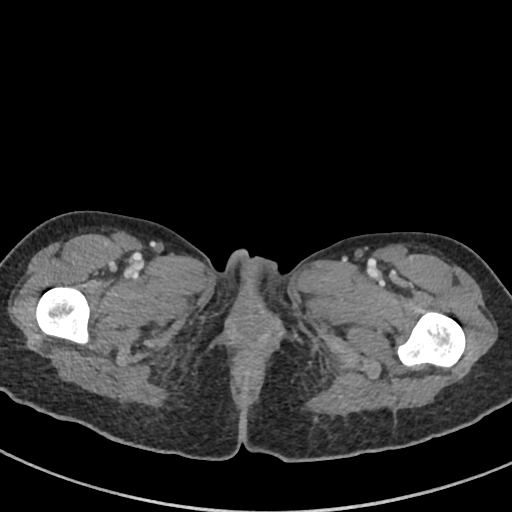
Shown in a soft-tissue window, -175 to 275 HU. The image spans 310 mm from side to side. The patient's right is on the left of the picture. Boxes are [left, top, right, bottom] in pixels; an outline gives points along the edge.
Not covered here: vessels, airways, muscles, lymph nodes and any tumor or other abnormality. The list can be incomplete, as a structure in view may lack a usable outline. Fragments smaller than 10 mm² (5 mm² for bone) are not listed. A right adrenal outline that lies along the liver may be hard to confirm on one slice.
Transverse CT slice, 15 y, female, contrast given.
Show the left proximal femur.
Outline 429,313 442,314 459,325 465,337 463,351 457,361 449,366 429,362 404,365 400,360 398,347 408,341 419,320.
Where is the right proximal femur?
Outline 57,287 79,291 87,303 89,308 87,321 88,339 84,344 50,335 44,332 38,324 36,308 39,301 45,293.
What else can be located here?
Skin surface: outline 81,210 110,212 154,222 173,231 217,264 242,251 266,258 282,268 290,268 336,242 380,232 426,232 456,240 476,253 511,293 510,404 464,429 413,447 307,462 284,461 251,451 241,451 217,461 156,453 117,443 85,427 23,405 0,390 0,261 45,221